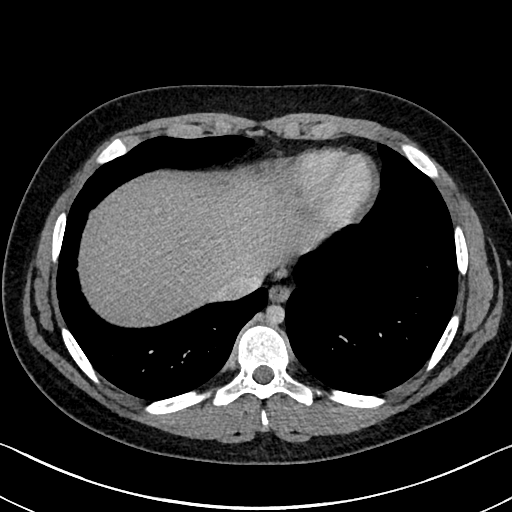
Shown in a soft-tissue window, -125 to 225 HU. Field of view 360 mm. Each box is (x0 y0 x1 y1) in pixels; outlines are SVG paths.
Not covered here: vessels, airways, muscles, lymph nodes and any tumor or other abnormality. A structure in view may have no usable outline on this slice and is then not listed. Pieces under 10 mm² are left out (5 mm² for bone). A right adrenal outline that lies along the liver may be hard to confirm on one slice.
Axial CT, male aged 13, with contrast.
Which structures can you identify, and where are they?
- Spinal canal: (254 366 273 383)
- Right lung: outline M161 136L184 140L240 136L249 139L251 144L235 155L209 165H168L144 171L118 185L92 207L81 230L74 268L79 291L87 305L111 326L141 330L173 322L209 304L235 302L260 288L267 291V301L241 326L227 358L208 379L188 391L149 399L122 389L92 364L64 319L57 287L66 222L87 180L101 166L125 155L139 144Z with a hole M188 349L190 351L182 364L181 355Z
- Left lung: outline M382 146L402 156L437 189L451 221L457 290L443 332L429 356L412 375L378 393H353L325 383L296 356L286 330V305L291 294L300 287L294 273L302 259L311 252L342 242L346 234L362 224L371 212L384 189L382 173L386 161L380 152Z with a hole M339 333L348 339V344L337 336Z
- Heart: outline M312 147L356 149L366 153L373 161L379 177V188L371 206L359 220L349 221L328 231L305 208L294 185L291 167L300 154Z
- Esophagus: (269 285 289 302)
- Liver: outline M283 156L292 157L287 172L302 208L318 227L329 234L315 248L263 275L224 279L203 303L178 317L153 325H118L104 318L90 304L78 272L79 250L91 213L111 193L136 178L157 171L209 172Z
- Skeleton: (52 214 65 259); outline M63 330H66L72 336L84 354L97 380L96 381L92 379L73 358L64 341L62 334Z; outline M117 139L124 146L125 151L120 155H117L111 159L101 162L99 160L101 154Z; outline M191 392L197 396L203 397L199 401L173 412L155 414L151 413L147 409L154 402L173 398Z; outline M256 326L272 329L283 340L287 354L285 372L295 382L311 392L309 405L281 391L262 398L245 392L226 404L216 405L214 403L217 392L239 374L242 368L238 360L240 340L250 328Z with a hole M260 364L268 365L274 372V378L265 385L256 383L251 377L253 370Z; (262 412 267 424); (332 391 383 407); outline M404 146L414 148L426 156L435 167L436 175L431 176L417 167L408 157L403 148Z; outline M453 317L457 318V327L452 340L436 363L432 367L428 368L432 355L449 322Z; (455 228 467 273)
- Outer skin contour: outline M188 84H337L378 90L428 110L467 142L511 211V355L494 384L479 401L447 421L346 457L291 465H234L169 457L114 441L72 419L36 386L12 347L1 316L0 296L1 261L16 213L32 177L60 136L98 106L140 90Z